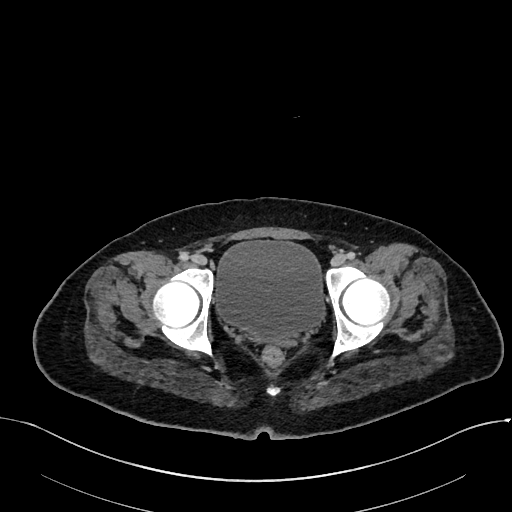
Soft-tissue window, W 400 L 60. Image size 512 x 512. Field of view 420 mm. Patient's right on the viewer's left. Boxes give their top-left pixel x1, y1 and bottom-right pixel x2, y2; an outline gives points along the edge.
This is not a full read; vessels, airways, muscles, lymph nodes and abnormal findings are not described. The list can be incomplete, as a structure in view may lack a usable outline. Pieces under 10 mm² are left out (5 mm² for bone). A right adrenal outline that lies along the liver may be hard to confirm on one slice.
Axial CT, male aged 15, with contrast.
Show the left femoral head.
At x1=342 y1=278 x2=390 y2=325.
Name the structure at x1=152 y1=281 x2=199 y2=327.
Right femoral head.
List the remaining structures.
Urinary bladder: outline [254, 240, 293, 242, 314, 255, 320, 267, 325, 305, 325, 314, 318, 322, 288, 335, 264, 336, 230, 324, 218, 313, 216, 276, 220, 259, 232, 246]
Rectum: x1=261 y1=344 x2=284 y2=370
Other bones: outline [189, 268, 209, 270, 213, 277, 213, 286, 205, 325, 211, 349, 210, 353, 182, 347, 167, 337, 162, 330, 164, 325, 170, 328, 187, 326, 194, 320, 199, 311, 200, 298, 196, 291, 189, 284, 172, 278]; x1=269 y1=389 x2=276 y2=394; outline [346, 266, 356, 268, 365, 275, 353, 281, 343, 292, 341, 304, 345, 313, 351, 320, 361, 326, 373, 326, 380, 322, 382, 326, 379, 332, 368, 342, 335, 355, 334, 345, 338, 333, 338, 325, 326, 282, 326, 273, 333, 268]
Skin surface: outline [265, 196, 342, 206, 398, 222, 426, 236, 465, 270, 493, 314, 503, 341, 503, 356, 497, 370, 484, 379, 462, 385, 394, 415, 337, 433, 304, 439, 276, 439, 267, 435, 235, 439, 151, 425, 73, 395, 46, 378, 34, 356, 34, 327, 58, 287, 83, 262, 113, 240, 161, 216, 199, 204]